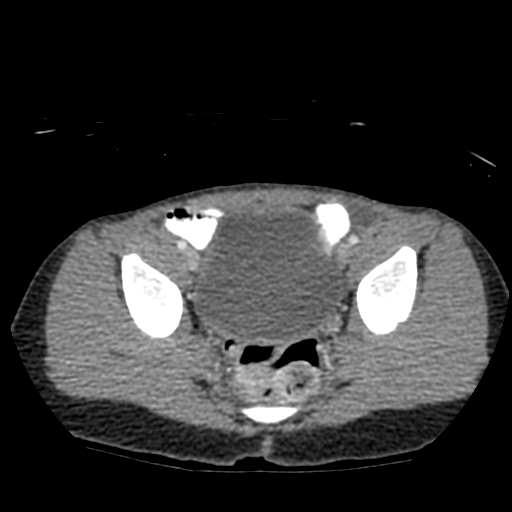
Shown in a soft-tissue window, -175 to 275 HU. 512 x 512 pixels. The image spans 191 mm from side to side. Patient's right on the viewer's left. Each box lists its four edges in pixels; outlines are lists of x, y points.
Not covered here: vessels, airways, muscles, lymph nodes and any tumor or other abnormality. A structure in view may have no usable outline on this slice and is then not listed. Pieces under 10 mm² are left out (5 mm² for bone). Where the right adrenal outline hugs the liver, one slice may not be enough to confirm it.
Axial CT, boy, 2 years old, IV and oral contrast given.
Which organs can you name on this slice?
Small intestine, large intestine, urinary bladder and rectum.
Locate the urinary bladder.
Outline (258, 210) (305, 212) (313, 220) (325, 251) (337, 263) (342, 282) (340, 296) (326, 318) (311, 331) (279, 338) (246, 337) (210, 323) (199, 312) (198, 280) (212, 236) (228, 215).
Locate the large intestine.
At left=163, top=204, right=225, bottom=250.
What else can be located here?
Small intestine: left=314, top=202, right=350, bottom=251
Rectum: outline (314, 333) (325, 363) (325, 380) (314, 396) (290, 403) (247, 403) (234, 398) (226, 389) (221, 369) (221, 347) (225, 336) (273, 341)
Bones: outline (132, 253) (137, 254) (146, 264) (166, 276) (180, 291) (182, 312) (179, 322) (175, 329) (165, 337) (148, 335) (137, 326) (130, 314) (122, 285) (122, 260) (125, 255); left=243, top=406, right=296, bottom=422; outline (403, 246) (411, 248) (416, 258) (416, 287) (411, 309) (405, 320) (398, 322) (393, 330) (376, 334) (367, 327) (360, 315) (356, 299) (358, 286) (371, 270) (389, 259)
Skin surface: outline (239, 182) (320, 185) (437, 210) (466, 227) (490, 254) (510, 285) (507, 299) (510, 305) (478, 381) (455, 415) (429, 442) (392, 457) (312, 467) (286, 467) (255, 461) (203, 465) (93, 443) (71, 431) (49, 406) (24, 363) (14, 333) (18, 306) (46, 257) (73, 231) (96, 218) (194, 190)